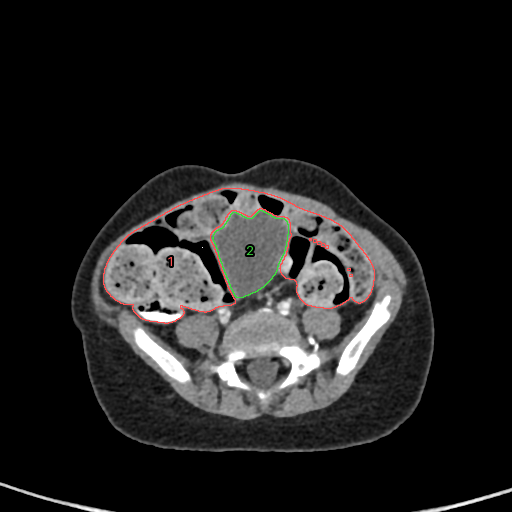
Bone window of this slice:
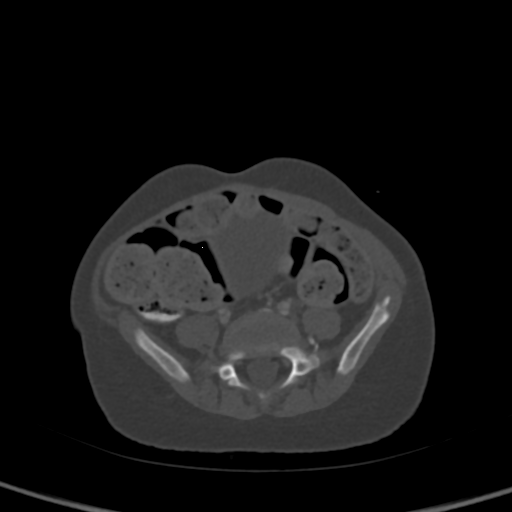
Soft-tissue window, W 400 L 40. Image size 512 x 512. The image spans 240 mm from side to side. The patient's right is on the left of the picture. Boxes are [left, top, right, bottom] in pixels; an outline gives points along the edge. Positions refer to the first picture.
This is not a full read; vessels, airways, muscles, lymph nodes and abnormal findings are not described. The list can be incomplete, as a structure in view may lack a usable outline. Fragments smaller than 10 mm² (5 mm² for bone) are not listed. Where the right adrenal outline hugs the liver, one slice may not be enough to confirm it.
Axial CT, 3 y, male, contrast given.
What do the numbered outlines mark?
1: large bowel
2: bladder
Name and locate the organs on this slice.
Large bowel: outline 221,188 271,194 341,225 373,266 374,280 368,297 360,303 350,297 332,308 305,304 296,292 296,282 285,278 279,268 291,235 289,220 261,208 251,216 232,210 210,235 235,303 206,312 181,305 183,315 164,323 142,319 133,311 132,304 120,303 110,296 103,284 104,268 128,234 180,204
Bladder: outline 259,210 287,221 285,250 275,274 263,287 243,297 236,297 212,237 232,212 251,218
Bone: outline 138,329 141,329 152,341 178,361 187,373 189,378 185,381 179,381 172,377 150,355 144,351 136,342 135,332; outline 235,351 242,351 244,353 242,357 234,360 232,364 238,379 247,387 246,388 229,385 226,380 220,377 216,369 227,362 229,360 229,355; outline 285,346 296,346 307,356 315,354 319,359 319,363 316,367 314,367 307,373 298,376 294,382 281,387 281,385 289,375 292,367 291,362 279,352; outline 386,296 390,297 390,300 386,306 389,317 370,336 353,368 345,374 338,372 337,368 339,362 347,345 365,325 375,305 377,303 381,303
Body surface (skin): outline 280,158 305,161 334,175 396,230 415,253 427,285 434,331 431,364 416,408 399,427 377,440 329,451 182,451 154,447 126,436 109,421 94,394 72,316 74,280 87,249 116,210 143,184 165,170 198,165 234,172